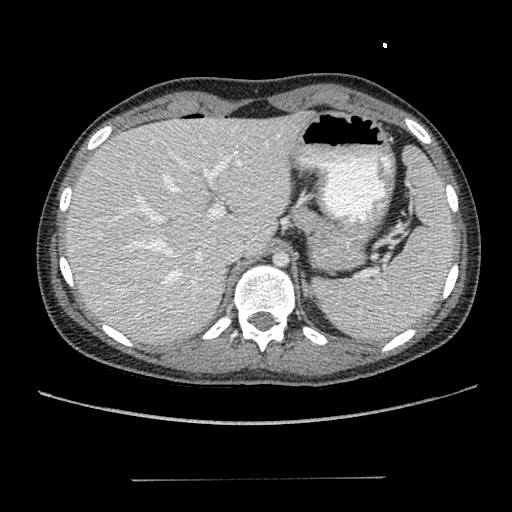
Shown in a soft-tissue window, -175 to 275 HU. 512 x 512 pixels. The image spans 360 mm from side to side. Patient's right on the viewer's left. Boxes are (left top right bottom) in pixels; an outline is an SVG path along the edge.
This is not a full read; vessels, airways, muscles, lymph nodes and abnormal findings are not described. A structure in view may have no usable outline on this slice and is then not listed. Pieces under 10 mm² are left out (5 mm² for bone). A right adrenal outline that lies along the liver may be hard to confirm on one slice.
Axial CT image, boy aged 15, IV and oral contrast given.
Anatomy:
[{"structure": "vertebral canal", "location": ["(251 311 275 331)"]},
{"structure": "liver", "location": ["outline M308 111L314 113L301 126L289 150L288 198L276 218L275 233L262 250L228 266L218 305L198 333L179 343H141L112 328L91 311L82 299L70 266L67 221L80 175L104 143L127 130L162 120L267 119Z"], "area": "area 192.1 cm²"},
{"structure": "spleen", "location": ["outline M409 144L420 149L429 159L443 184L454 232L453 260L436 300L418 320L388 337H355L335 326L324 315L310 281L312 278H371L402 252L411 233L422 224L414 209V188L403 160L404 147Z"], "area": "area 56.4 cm²"},
{"structure": "stomach", "location": ["outline M323 110L371 116L384 128L393 149L396 179L391 201L365 241L347 235L323 217L317 188L319 175L316 172L301 173L291 161L292 149L300 132L314 115Z", "(308 236 364 271)"], "area": "area 54.0 cm²"},
{"structure": "pancreas", "location": ["outline M301 206L313 210L335 230L356 242L362 243L364 245V248L362 250L344 249L332 245L312 233L307 234L300 230L294 225L292 221V211L295 208Z"], "area": "area 6.4 cm²"},
{"structure": "left adrenal", "location": ["(300 273 310 301)"]},
{"structure": "bone", "location": ["(60 188 72 210)", "outline M61 258L65 259L70 267L73 282L72 285H70L67 282L60 269Z", "outline M107 126L110 127V132L108 136L94 148H88V143L91 137L102 128Z", "outline M104 325H107L125 336L131 345H125L108 335L102 327Z", "outline M223 318L228 319L229 324L214 338L204 339V334L215 323Z", "outline M258 266L283 272L291 282L294 296L293 308L287 315L283 327V337L279 341L271 339L263 350L256 341L243 336L238 309L234 302L238 282L247 271Z with a hole M256 314L269 318L270 323L260 329L257 326L260 322L251 320Z", "outline M306 327L311 328L321 334L326 340L325 343L317 344L308 338L303 332L304 328Z", "outline M409 329L413 330L414 333L408 340L391 349L384 351L382 349L396 336Z", "outline M407 119L414 121L421 126L429 136L430 141L426 143L415 135L407 126Z", "outline M455 265L457 266L458 270L457 277L451 291L446 297H444L443 292L447 275L451 268Z", "(445 185 457 210)"]},
{"structure": "body surface (skin)", "location": ["outline M314 72L351 74L389 90L418 110L439 131L455 155L471 191L481 240L475 296L456 333L434 350L394 369L324 387L237 384L202 387L177 383L105 365L86 357L67 343L53 325L42 300L36 267V240L50 186L79 136L111 107L145 88L168 80L192 76L263 80Z"]}]